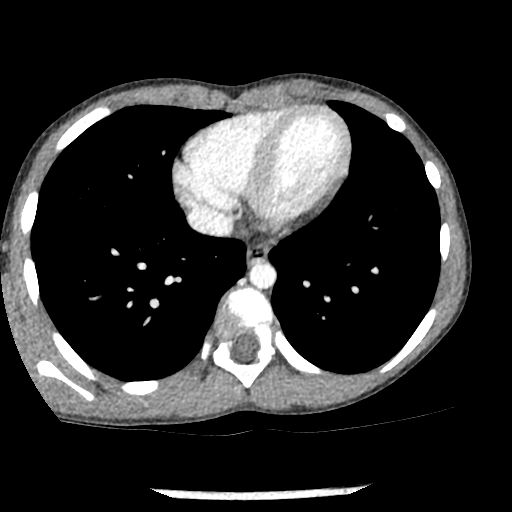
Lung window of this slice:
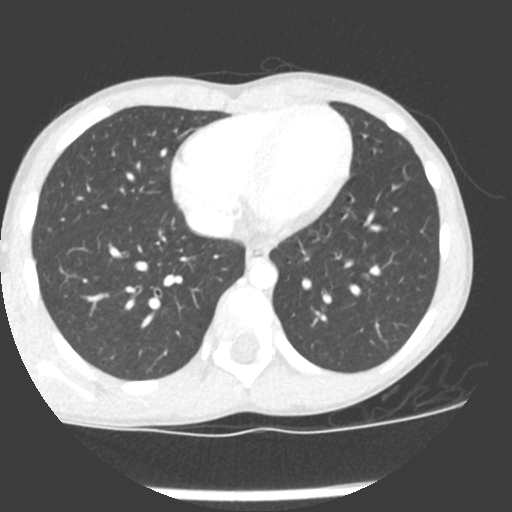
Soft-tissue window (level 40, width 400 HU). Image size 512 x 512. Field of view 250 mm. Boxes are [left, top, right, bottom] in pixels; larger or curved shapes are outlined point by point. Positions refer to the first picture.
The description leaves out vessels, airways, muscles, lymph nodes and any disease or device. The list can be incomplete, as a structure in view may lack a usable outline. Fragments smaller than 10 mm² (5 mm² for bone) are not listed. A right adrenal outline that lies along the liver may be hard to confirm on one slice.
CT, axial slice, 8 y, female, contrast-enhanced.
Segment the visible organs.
[{"structure": "right lung", "location": ["outline 131,106 174,106 188,110 218,110 226,114 197,128 179,146 169,172 171,192 185,223 196,234 235,240 245,247 243,274 217,300 213,318 197,352 176,371 156,379 120,379 84,359 52,320 40,294 36,260 32,256 32,228 40,191 56,159 91,126 with a hole 170,273 180,275 182,281 165,286 163,279 with a hole 99,293 107,295 95,303 87,298 with a hole 154,295 160,300 156,310 147,303"]},
{"structure": "heart", "location": ["outline 303,105 324,105 332,109 344,122 349,135 347,172 326,205 308,221 277,238 221,236 195,230 178,200 173,182 174,164 186,144 198,132 218,122"]},
{"structure": "spinal canal", "location": ["outline 242,334 250,334 254,336 259,342 259,349 255,357 249,361 237,360 234,358 230,350 237,337"]},
{"structure": "esophagus", "location": ["[247, 245, 266, 268]"]},
{"structure": "left lung", "location": ["outline 333,101 352,104 372,114 413,147 435,193 439,210 439,272 427,310 407,340 388,359 355,373 325,369 301,355 288,340 272,306 278,270 270,260 270,251 313,222 330,205 350,175 352,135 345,119 330,106"]},
{"structure": "bones", "location": ["outline 32,192 35,192 37,194 35,215 30,228 24,233 21,228 21,212 27,197", "outline 26,259 29,259 33,263 35,269 38,286 36,303 34,303 29,296 23,275 23,267", "outline 42,360 51,362 64,376 76,385 88,391 93,396 93,398 91,400 86,399 79,392 60,379 41,375 37,369 37,364", "outline 55,333 58,334 84,362 91,371 94,378 91,379 86,377 75,369 64,358 57,348 53,339 53,335", "outline 97,108 106,108 108,110 108,113 88,126 65,146 58,149 57,143 62,135 80,118", "[122, 381, 157, 394]", "[202, 344, 209, 358]", "outline 244,288 251,288 259,292 269,305 271,320 268,327 271,332 271,346 274,349 269,361 248,387 233,373 218,365 214,361 213,356 213,353 221,343 230,342 227,346 229,358 234,363 250,365 256,364 260,360 257,354 261,345 254,327 239,324 242,319 230,310 228,303 232,292", "outline 277,332 280,332 292,348 301,357 316,367 319,370 319,372 307,372 293,366 287,360 275,343 275,335", "outline 431,310 435,311 435,315 429,329 421,341 394,366 383,372 381,370 402,350 425,316", "[386, 113, 405, 131]", "[425, 161, 440, 187]", "[440, 223, 450, 259]"]},
{"structure": "skin surface", "location": ["outline 299,73 346,80 386,97 413,120 445,161 461,201 471,253 467,294 451,327 402,375 371,395 337,409 297,415 245,411 196,423 130,428 83,425 60,417 32,379 1,302 1,214 33,144 63,114 88,98 121,84 153,78 243,84"]}]